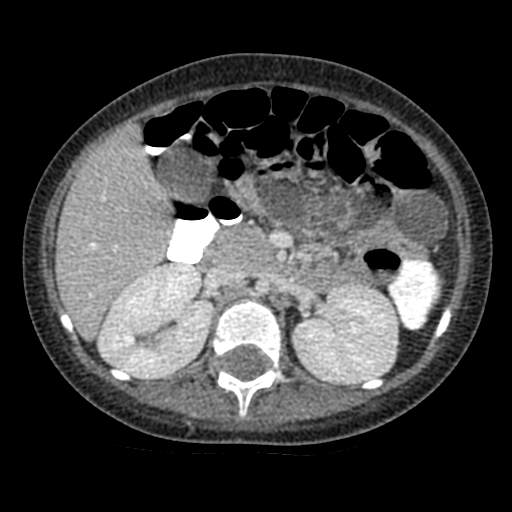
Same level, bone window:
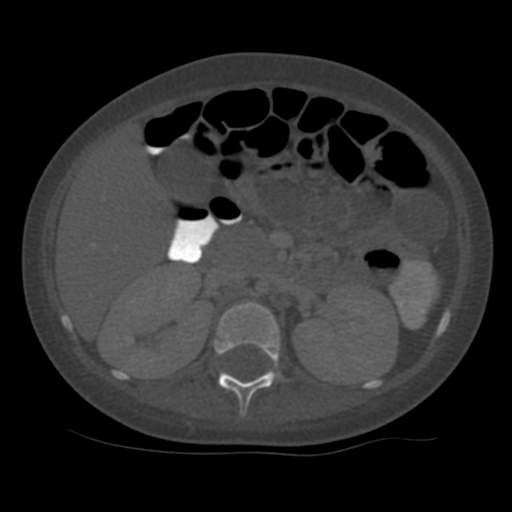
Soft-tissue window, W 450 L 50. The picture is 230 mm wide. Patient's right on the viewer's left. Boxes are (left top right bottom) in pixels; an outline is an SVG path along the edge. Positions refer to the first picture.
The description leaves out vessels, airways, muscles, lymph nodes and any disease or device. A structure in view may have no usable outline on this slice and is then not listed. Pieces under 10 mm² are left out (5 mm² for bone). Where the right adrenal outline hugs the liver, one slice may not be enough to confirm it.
Axial CT, 3-year-old boy, with intravenous and oral contrast.
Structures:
Spinal canal: outline M245 345L260 350L265 357L266 366L264 370L256 377H236L228 370L224 362V358L232 349Z
Liver: outline M129 125L138 129L143 157L172 217V226L162 258L117 293L107 307L94 339L86 341L74 326L58 291L55 273L58 225L66 195L82 164L108 137Z; about 31.3 cm² on this slice
Gallbladder: outline M175 152L186 154L209 168L211 187L203 201L193 202L179 199L172 195L161 183L159 178L160 162Z; about 4.1 cm² on this slice
Pancreas: outline M240 233L255 236L269 242L273 248V255L271 259L258 267L250 269H242L225 264L222 261V254L230 240Z; about 2.9 cm² on this slice
Duodenum: outline M226 230H233L234 232L219 252V261L225 267L213 265L206 271H201L198 268V264L203 258L207 248L218 237L221 232Z; outline M274 263L282 264L302 273L339 274L352 276L357 279L336 285L326 292H320L282 273L270 272L265 270L269 265Z; about 3.5 cm² on this slice
Small intestine: outline M259 84L302 86L346 98L388 117L414 138L429 158L433 187L449 211V233L438 251L428 259L405 256L397 274L383 286L374 285L352 271L304 269L295 255V236L280 225H267L248 213L211 165L187 150L210 92Z; about 69.4 cm² on this slice
Large intestine: outline M194 99H201L203 105L200 117L191 131L189 139L170 147L159 155L150 156L146 154L141 141L143 124L151 117L166 112L178 103Z; outline M214 193L234 200L244 214L242 221L231 227H221L204 247L203 254L196 263L169 260L166 257V250L175 220L166 194L188 204L203 205Z; outline M405 258L432 262L441 281V296L424 325L418 330L405 327L392 298L385 288L389 282L399 275Z; about 16.8 cm² on this slice
Right kidney: outline M168 263L187 264L198 271L201 284L196 296L209 299L213 305L209 331L197 356L177 371L160 379H138L104 360L98 351V334L118 295L143 274Z; about 19.9 cm² on this slice
Left kidney: outline M346 284L369 286L391 302L397 317L398 351L395 363L387 373L362 383L338 385L322 381L300 363L292 346V332L301 320L324 319L327 316L328 293Z; about 16.5 cm² on this slice
Skeleton: (61 314 72 330); (112 370 129 379); outline M251 302L268 309L277 324L279 330L277 367L281 377H276L268 387L258 388L252 394L245 413L241 415L237 395L218 383L220 372H225L242 382L252 381L270 370L274 362L254 343H240L218 354L213 341L219 338L216 332L222 315L237 304Z; (364 380 379 388); (436 310 450 335)
Outer skin contour: outline M234 53L319 58L355 68L395 88L423 109L450 136L473 170L485 199L491 226V274L483 313L470 344L447 377L423 400L393 420L353 437L316 445L280 447L187 444L148 435L112 418L81 396L49 358L30 318L22 273L24 228L36 186L57 151L86 120L128 90L179 66Z